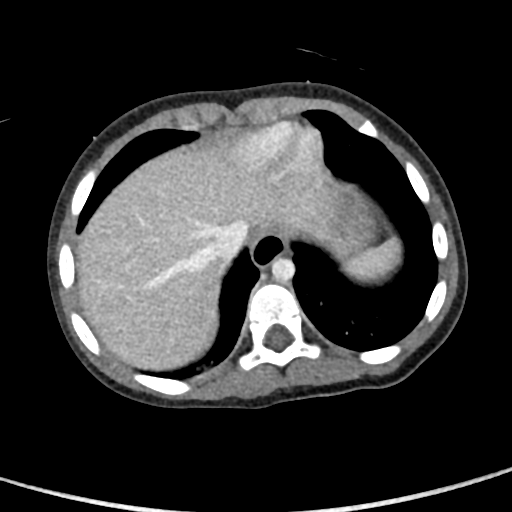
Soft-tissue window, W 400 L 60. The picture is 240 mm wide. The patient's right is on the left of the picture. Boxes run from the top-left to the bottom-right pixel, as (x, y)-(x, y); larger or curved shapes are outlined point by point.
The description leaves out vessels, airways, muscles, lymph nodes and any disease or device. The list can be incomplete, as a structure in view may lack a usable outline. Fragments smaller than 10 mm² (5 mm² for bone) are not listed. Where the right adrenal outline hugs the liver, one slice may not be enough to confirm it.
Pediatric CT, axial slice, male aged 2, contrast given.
On this slice:
Spinal canal: (264, 326)-(292, 351)
Right lung: outline (162, 129) (180, 130) (193, 133) (196, 136) (188, 142) (180, 143) (154, 155) (134, 168) (109, 191) (80, 228) (80, 214) (96, 180) (107, 164) (137, 137) (147, 132); outline (245, 252) (257, 269) (258, 277) (249, 291) (239, 333) (233, 347) (224, 358) (218, 361) (207, 359) (206, 357) (216, 341) (221, 326) (220, 298) (224, 279) (236, 260)
Left lung: outline (311, 110) (329, 112) (359, 134) (380, 143) (401, 167) (429, 222) (436, 265) (435, 282) (418, 321) (388, 345) (354, 349) (332, 340) (308, 316) (294, 287) (298, 270) (294, 260) (298, 254) (297, 246) (318, 252) (338, 277) (362, 295) (380, 293) (395, 286) (406, 270) (408, 259) (406, 239) (382, 200) (361, 180) (336, 173) (328, 164) (322, 131) (306, 115)
Heart: outline (281, 120) (301, 122) (316, 130) (321, 139) (319, 170) (300, 185) (289, 189) (272, 187) (244, 174) (229, 162) (225, 154) (229, 146) (244, 133)
Esophagus: (252, 234)-(286, 268)
Liver: outline (216, 139) (231, 140) (224, 156) (234, 169) (270, 188) (292, 190) (317, 174) (331, 178) (354, 198) (339, 216) (340, 236) (352, 245) (368, 245) (340, 261) (332, 251) (318, 243) (274, 231) (261, 233) (246, 244) (250, 224) (244, 218) (235, 218) (221, 225) (213, 235) (211, 246) (218, 256) (230, 261) (219, 283) (218, 325) (209, 347) (201, 356) (179, 367) (163, 370) (136, 367) (121, 359) (104, 343) (84, 309) (79, 265) (82, 237) (98, 207) (140, 167) (178, 148)
Spleen: (341, 236)-(402, 283)
Stomach: (340, 201)-(377, 243)
Bones: (59, 245)-(74, 287); outline (90, 172) (93, 172) (94, 174) (91, 188) (81, 209) (78, 213) (74, 214) (72, 212) (72, 200) (75, 191) (80, 182); outline (72, 314) (78, 315) (89, 328) (97, 342) (97, 353) (91, 351) (80, 339) (72, 323); outline (137, 375) (176, 380) (184, 383) (188, 387) (188, 389) (179, 394) (167, 394) (152, 389) (139, 382) (135, 378) (135, 376); outline (270, 284) (281, 286) (293, 296) (299, 310) (301, 340) (309, 346) (317, 347) (319, 353) (316, 357) (296, 356) (283, 365) (262, 362) (249, 369) (244, 369) (240, 364) (240, 359) (254, 348) (249, 318) (251, 299) (259, 289) with a hole (276, 322) (283, 324) (296, 339) (281, 353) (267, 349) (261, 343) (265, 331); (359, 121)-(376, 135); (361, 346)-(399, 364); (406, 163)-(428, 201); outline (440, 282) (444, 282) (446, 288) (444, 300) (438, 312) (432, 319) (429, 319) (426, 314) (426, 309) (435, 287); (432, 223)-(447, 257)
Skin surface: outline (274, 82) (317, 82) (346, 90) (394, 120) (427, 155) (449, 193) (465, 247) (467, 291) (457, 322) (445, 340) (412, 373) (386, 387) (287, 401) (255, 409) (176, 409) (125, 397) (99, 381) (82, 364) (72, 350) (54, 309) (46, 250) (50, 222) (62, 187) (92, 140) (111, 122) (141, 104) (180, 92) (224, 91)